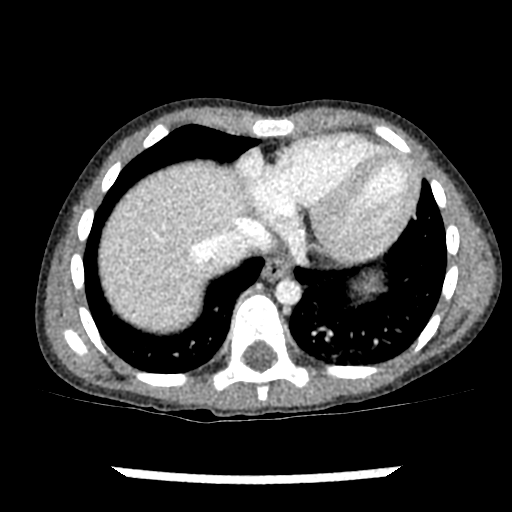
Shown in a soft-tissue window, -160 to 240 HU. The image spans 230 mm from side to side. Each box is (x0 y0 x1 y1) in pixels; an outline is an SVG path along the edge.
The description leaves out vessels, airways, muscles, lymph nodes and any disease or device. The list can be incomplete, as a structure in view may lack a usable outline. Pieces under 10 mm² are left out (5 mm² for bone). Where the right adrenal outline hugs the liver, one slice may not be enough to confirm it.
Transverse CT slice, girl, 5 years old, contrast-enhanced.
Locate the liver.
Outline M206 161L231 168L249 214L239 215L235 219V227L215 242L211 252L212 274L204 284L201 306L194 319L169 333L142 329L122 318L104 291L99 272V249L104 227L123 197L148 176L173 166Z.
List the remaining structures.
- Right lung: outline M191 124L230 136L250 138L254 143L229 160L196 155L160 165L134 180L113 202L99 228L95 245V276L109 319L118 320L146 338H179L206 313V297L214 283L237 272L251 260L258 259L262 265L252 283L244 289H237L229 308L221 315L229 322L227 330L208 359L188 369L180 370L178 367L177 371H150L121 357L102 336L88 302L84 255L96 213L120 173L137 156L175 130Z with a hole M190 337L196 340V355L192 357L186 350L176 362L171 352L186 347Z
- Heart: outline M336 131L368 136L407 156L419 169V192L407 224L380 255L352 266L305 268L296 262L285 244L252 214L234 164L254 147L265 149Z
- Spinal canal: (245 340 274 371)
- Esophagus: (262 255 290 281)
- Spleen: (350 267 384 298)
- Left lung: outline M424 182L431 191L443 225V280L425 324L405 347L395 351L391 339L383 335H369L362 316L381 311V304L397 290L394 286L395 244L408 225L418 218V203Z with a hole M385 311L392 317L393 325L412 329L413 332L400 336L390 329L384 334L381 327Z
- Bones: (64 330 86 354); (70 254 83 288); (77 209 93 240); (79 307 105 353); (102 162 120 191); (137 373 185 386); (144 125 167 147); outline M255 295L265 296L275 306L283 330L287 356L296 368H302L307 372L308 379L304 385L297 386L285 378L261 382L240 380L220 390L214 385V377L225 370L231 361L233 323L237 310L244 301Z with a hole M255 339H263L278 355V360L262 373L250 369L240 361L242 352Z; (253 120 293 135); (258 386 267 400); (328 366 376 378); (376 126 409 152); (415 315 439 350); (431 180 446 207); (443 266 458 298); (446 225 459 254)
- Skin surface: outline M196 98H222L258 104L347 100L389 110L421 130L467 183L497 243L501 262L499 293L489 317L476 336L446 362L388 394L304 415L221 417L195 411H151L84 393L64 381L49 365L41 350L35 317L42 259L56 218L86 165L116 131L154 108Z